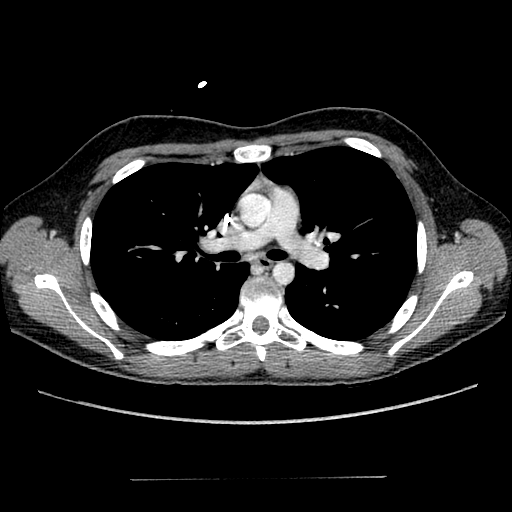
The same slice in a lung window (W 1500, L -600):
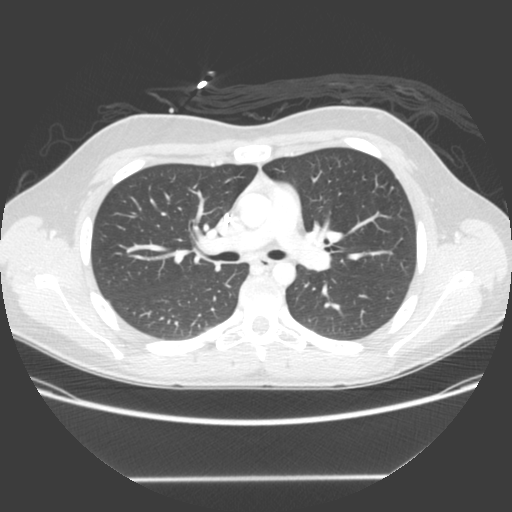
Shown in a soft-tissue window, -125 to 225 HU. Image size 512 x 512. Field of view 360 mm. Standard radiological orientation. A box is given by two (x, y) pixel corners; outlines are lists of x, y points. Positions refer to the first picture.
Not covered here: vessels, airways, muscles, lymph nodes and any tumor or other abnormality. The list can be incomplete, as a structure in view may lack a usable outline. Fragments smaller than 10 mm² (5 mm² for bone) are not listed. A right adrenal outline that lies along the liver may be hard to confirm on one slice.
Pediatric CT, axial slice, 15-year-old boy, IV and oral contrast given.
On this slice:
| Label | Position |
|---|---|
| Right lung | outline (171, 163) (201, 166) (253, 164) (257, 168) (255, 176) (214, 227) (206, 223) (201, 231) (196, 225) (193, 227) (196, 236) (193, 260) (196, 263) (202, 258) (207, 260) (208, 255) (236, 252) (239, 256) (236, 262) (246, 262) (249, 272) (239, 287) (233, 312) (220, 323) (184, 339) (154, 337) (127, 323) (100, 292) (91, 260) (94, 218) (108, 192) (143, 168) with a hole (198, 192) (204, 201) (204, 212) (198, 220) with a hole (148, 243) (160, 245) (163, 249) (127, 250) (134, 244) with a hole (176, 249) (188, 250) (178, 264) (172, 256) (164, 256) with a hole (218, 260) (223, 263) (216, 271) (213, 262); 103.0 cm² |
| Spinal canal | (251, 316)-(270, 333) |
| Esophagus | (256, 256)-(273, 269) |
| Left lung | outline (335, 147) (352, 148) (382, 161) (403, 188) (415, 221) (415, 270) (407, 292) (388, 321) (359, 339) (334, 339) (321, 335) (297, 321) (286, 303) (286, 289) (296, 277) (296, 266) (299, 264) (317, 272) (327, 269) (331, 258) (326, 247) (337, 242) (342, 234) (329, 229) (327, 223) (323, 226) (315, 223) (310, 231) (304, 228) (300, 198) (289, 183) (280, 179) (280, 159) with a hole (372, 216) (375, 217) (370, 222) (352, 230) (357, 223) with a hole (351, 253) (362, 255) (352, 260) (349, 257) with a hole (326, 303) (336, 303) (340, 308) (326, 307); 92.6 cm² |
| Bones | outline (39, 274) (49, 274) (56, 279) (60, 291) (67, 302) (69, 308) (91, 330) (108, 340) (121, 353) (121, 358) (116, 358) (114, 353) (104, 341) (82, 327) (66, 307) (62, 297) (56, 291) (50, 288) (39, 288) (36, 286) (34, 278); (79, 219)-(91, 263); outline (93, 293) (97, 294) (107, 303) (114, 315) (115, 322) (118, 328) (117, 329) (114, 329) (108, 325) (96, 311) (91, 301) (91, 295); outline (135, 160) (141, 160) (143, 162) (141, 167) (115, 182) (113, 180) (113, 177) (116, 173) (124, 166); outline (265, 296) (280, 298) (279, 307) (284, 308) (304, 328) (330, 340) (354, 342) (359, 344) (361, 349) (354, 354) (335, 354) (310, 341) (305, 342) (302, 350) (297, 350) (274, 340) (261, 345) (266, 354) (261, 360) (255, 345) (249, 341) (219, 350) (214, 339) (204, 339) (199, 347) (178, 355) (159, 355) (148, 348) (150, 344) (160, 341) (177, 342) (200, 336) (229, 319) (236, 311) (243, 314) (245, 306) (242, 297) (255, 303) with a hole (258, 315) (264, 316) (270, 326) (261, 335) (251, 328); (234, 145)-(269, 161); outline (348, 138) (359, 138) (365, 140) (373, 145) (380, 154) (376, 156) (353, 147) (346, 141); outline (461, 271) (470, 271) (473, 275) (472, 280) (465, 287) (456, 288) (452, 290) (441, 301) (426, 324) (392, 354) (390, 354) (389, 350) (395, 343) (409, 335) (427, 318) (450, 282) (450, 280); outline (412, 296) (415, 296) (416, 302) (411, 315) (397, 330) (393, 332) (390, 331) (396, 314) (403, 304); (417, 223)-(426, 271) |
| Skin surface | outline (334, 106) (370, 108) (396, 118) (410, 128) (461, 183) (510, 221) (510, 295) (502, 316) (486, 331) (432, 361) (383, 381) (298, 388) (132, 383) (77, 367) (40, 349) (14, 331) (1, 296) (2, 214) (13, 199) (60, 167) (94, 135) (123, 119) (146, 114) (190, 116) (233, 126) (259, 126) (301, 112) |